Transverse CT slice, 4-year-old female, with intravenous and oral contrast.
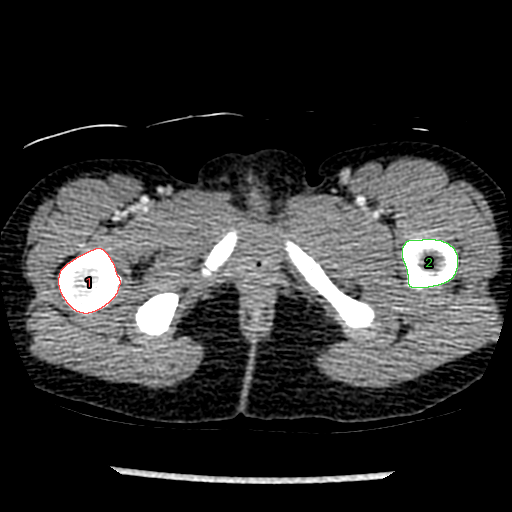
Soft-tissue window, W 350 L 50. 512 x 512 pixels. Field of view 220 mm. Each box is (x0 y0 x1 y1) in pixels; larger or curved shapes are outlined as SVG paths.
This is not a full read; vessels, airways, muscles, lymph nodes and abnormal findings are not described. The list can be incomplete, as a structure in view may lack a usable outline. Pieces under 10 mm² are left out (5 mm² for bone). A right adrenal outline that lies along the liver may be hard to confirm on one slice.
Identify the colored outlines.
1: right proximal femur
2: left proximal femur
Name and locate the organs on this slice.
| Organ or tissue | Where |
|---|---|
| Right proximal femur | outline M95 248H101L108 254L114 264L120 284L117 293L108 303L95 311L83 313L76 311L66 302L59 289L58 277L60 270L67 263Z |
| Left proximal femur | (402 239 457 287) |
| Other bones | (135 293 178 335); outline M230 232H232L236 236L235 244L233 246L232 251L228 257L214 270H210L208 274L203 273V271L208 268L205 265V262L211 251Z; outline M289 242L296 245L318 264L328 279L343 294L353 300L366 304L373 311L374 314L370 325L355 328L346 324L345 320L340 317L339 312L331 302L307 281L293 262L287 249Z |
| Outer skin contour | outline M395 140L431 142L462 154L491 177L510 208L511 271L507 299L510 303L485 367L475 381L456 395L414 415L367 423L233 419L175 424L135 419L63 399L44 390L31 376L1 303V223L24 195L50 172L83 160L127 158L150 162L175 174L189 175L218 156L264 149L287 152L313 166L350 148Z |